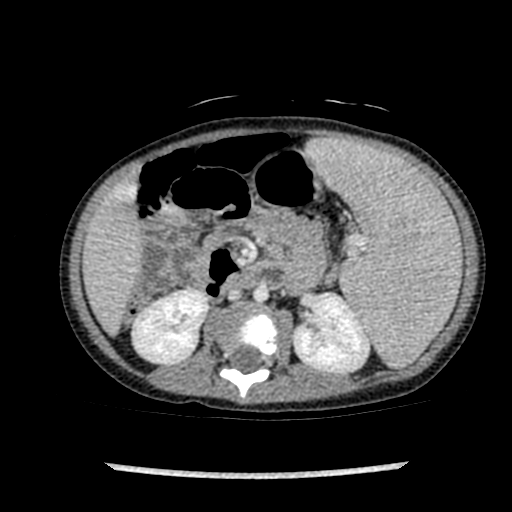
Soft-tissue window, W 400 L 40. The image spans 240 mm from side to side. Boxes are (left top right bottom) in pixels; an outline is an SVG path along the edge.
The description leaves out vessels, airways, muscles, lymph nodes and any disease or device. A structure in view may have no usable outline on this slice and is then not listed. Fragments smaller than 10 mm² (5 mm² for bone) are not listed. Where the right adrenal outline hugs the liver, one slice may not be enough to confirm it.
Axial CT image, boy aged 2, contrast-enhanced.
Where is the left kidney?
Outline M306 292H334L349 306L369 343L367 359L359 369L342 374L327 373L310 367L299 358L293 345V332L302 314L301 298Z; area 10.7 cm².
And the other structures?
Liver: outline M131 174L136 175L139 266L119 329L115 335H110L100 324L88 297L83 274V252L88 228L98 206L121 180Z; area 14.2 cm²
Large bowel: outline M138 282H143L149 287L152 292V297L135 314L130 324L126 326L124 324V317L130 299L134 292L135 285Z; outline M267 131L290 132L299 139L269 153L250 171L248 183L253 211L248 218L217 222L183 217L148 220L139 215V172L146 161L197 142Z; (323 258 338 286); area 22.9 cm²
Right kidney: outline M182 289L198 290L208 301V311L198 331L197 345L188 357L178 363L167 365L150 363L143 359L132 345V324L148 304Z; area 9.7 cm²
Small bowel: outline M258 207L300 213L327 224L326 265L312 289L289 295L287 289L294 277L292 266L285 260L262 256L256 242L249 236L213 245L206 251L199 288L185 286L156 292L140 277L142 224L185 220L234 225L251 219Z; area 21.0 cm²
Duodenum: outline M218 246L227 247L241 265L270 260L282 262L290 268L291 278L286 285L279 288L266 285L239 287L228 292L220 302H213L205 293L204 276L207 256L212 249Z; area 6.2 cm²
Vertebral canal: (231 349 261 372)
Stomach: outline M287 148L299 150L305 155L320 184L321 191L317 199L300 209L272 207L260 201L252 191L251 178L255 168L269 156Z; area 7.2 cm²
Spleen: outline M314 138L351 140L401 158L439 190L457 224L462 250V274L457 296L438 333L405 367L393 368L383 361L341 288L340 268L346 259L365 250V235L346 200L323 180L307 155L305 146Z; area 46.1 cm²
Bone: outline M224 369H236L244 375L253 373L260 369H265L267 370L268 375L264 380L252 383L246 390L245 395L242 397L239 388L234 383L220 375L221 371Z; (245 315 276 354)
Body surface (skin): outline M285 116L333 118L394 134L430 154L455 180L473 208L485 252L483 292L467 336L443 368L415 391L392 400L345 409L303 413L221 411L161 402L125 387L86 352L64 310L59 281L60 252L76 206L96 179L113 164L190 126L225 118Z